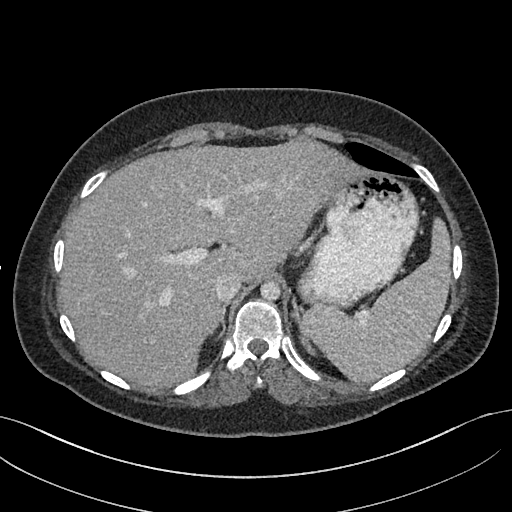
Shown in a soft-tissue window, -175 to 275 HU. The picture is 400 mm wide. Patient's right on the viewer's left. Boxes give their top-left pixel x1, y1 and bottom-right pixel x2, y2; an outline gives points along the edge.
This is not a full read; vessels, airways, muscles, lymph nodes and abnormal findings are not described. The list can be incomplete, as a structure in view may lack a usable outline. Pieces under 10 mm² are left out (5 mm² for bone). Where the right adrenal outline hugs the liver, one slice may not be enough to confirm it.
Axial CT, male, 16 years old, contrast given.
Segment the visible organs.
The liver is at outline [296, 139, 325, 144, 362, 166, 364, 171, 351, 173, 341, 180, 280, 261, 244, 281, 233, 296, 222, 301, 199, 348, 194, 372, 173, 385, 153, 388, 134, 383, 100, 364, 74, 328, 65, 287, 66, 237, 75, 215, 87, 199, 118, 169, 149, 154, 200, 146, 261, 148]. Right adrenal gland: outline [224, 304, 224, 332, 217, 340, 215, 340, 223, 329, 222, 323, 220, 321, 210, 334, 209, 329, 221, 315]. The spinal canal is at x1=249 y1=339 x2=266 y2=354. The left adrenal gland is at x1=290 y1=302 x2=299 y2=322. Stomach: outline [372, 172, 386, 174, 401, 182, 417, 202, 419, 222, 403, 263, 388, 282, 349, 310, 328, 303, 309, 305, 299, 296, 295, 285, 306, 269, 316, 243, 328, 234, 325, 221, 330, 200, 345, 179, 354, 174]. The left kidney is at outline [298, 336, 303, 336, 309, 340, 315, 349, 317, 354, 316, 356, 311, 355, 306, 351, 300, 342]. Spleen at outline [437, 219, 443, 222, 449, 239, 450, 280, 435, 328, 422, 349, 404, 366, 369, 382, 351, 379, 303, 331, 304, 315, 311, 308, 323, 305, 336, 308, 347, 316, 366, 316, 385, 291, 430, 257, 432, 229]. Left lung at outline [354, 142, 362, 144, 364, 146, 368, 146, 397, 160, 410, 168, 414, 172, 414, 174, 401, 175, 399, 173, 391, 173, 379, 169, 372, 169, 359, 163, 347, 149, 347, 145]. Skeleton: x1=54 y1=240 x2=64 y2=270; outline [63, 315, 69, 320, 71, 324, 74, 334, 73, 340, 66, 334, 61, 326, 60, 317]; outline [102, 172, 104, 173, 104, 176, 99, 184, 87, 195, 82, 197, 82, 191, 86, 183, 92, 177]; outline [103, 371, 107, 371, 121, 378, 129, 387, 127, 389, 108, 381, 102, 376, 101, 373]; outline [207, 372, 209, 374, 206, 379, 195, 389, 182, 394, 178, 394, 175, 392, 175, 389, 179, 385]; outline [249, 302, 266, 303, 277, 312, 280, 320, 281, 338, 287, 337, 289, 339, 298, 357, 318, 376, 318, 379, 315, 380, 305, 376, 291, 364, 286, 357, 281, 340, 279, 341, 278, 357, 268, 356, 262, 359, 262, 355, 269, 348, 268, 343, 263, 338, 254, 337, 248, 342, 247, 348, 256, 358, 248, 357, 240, 366, 234, 369, 228, 367, 228, 362, 235, 351, 233, 350, 222, 357, 224, 346, 228, 340, 232, 345, 234, 344, 233, 334, 238, 312]; outline [402, 369, 405, 372, 401, 377, 395, 381, 379, 389, 371, 389, 371, 387, 382, 378]; outline [416, 166, 421, 166, 429, 172, 437, 187, 437, 190, 431, 187, 420, 176, 415, 169]; outline [446, 315, 450, 317, 449, 325, 443, 334, 434, 341, 434, 337, 438, 326, 443, 317]; x1=453 y1=246 x2=462 y2=277. Outer skin contour at outline [208, 88, 315, 88, 369, 98, 409, 117, 445, 149, 465, 177, 481, 209, 493, 243, 499, 281, 497, 316, 491, 338, 468, 369, 422, 395, 350, 425, 289, 437, 227, 439, 170, 433, 121, 419, 95, 407, 32, 364, 16, 329, 14, 277, 32, 223, 60, 171, 99, 128, 129, 108, 162, 96].